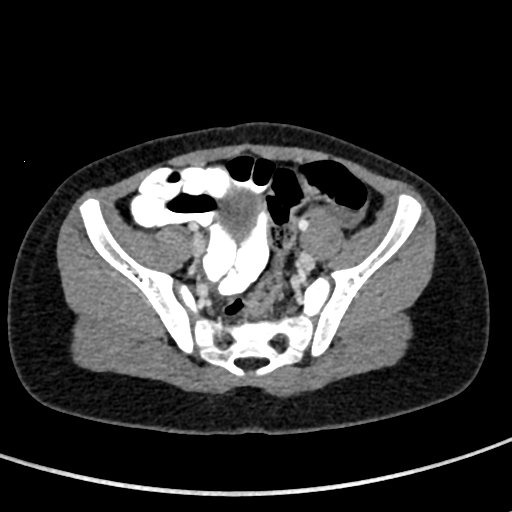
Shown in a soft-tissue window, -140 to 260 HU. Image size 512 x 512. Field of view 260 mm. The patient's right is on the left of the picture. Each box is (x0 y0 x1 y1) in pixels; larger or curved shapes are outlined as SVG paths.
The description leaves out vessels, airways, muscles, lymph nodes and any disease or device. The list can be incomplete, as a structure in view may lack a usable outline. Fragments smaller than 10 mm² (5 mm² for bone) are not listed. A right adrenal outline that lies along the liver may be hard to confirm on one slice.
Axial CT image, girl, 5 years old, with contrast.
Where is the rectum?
Outline M238 296L244 298L248 303L251 308L252 315L250 317H226L222 315V307L227 302Z.
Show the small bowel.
Outline M241 154L276 163L263 201L269 260L247 290L226 296L213 290L204 279L201 260L208 245V235L198 220L145 227L133 217L130 202L142 180L157 167L212 166Z with a hole M232 182L246 184L260 199L256 227L239 245L221 229L213 216L218 210L217 200Z.
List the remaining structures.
Bladder: outline M232 184L245 186L258 200V210L253 228L247 237L240 242L233 239L216 218V215L220 211L219 202L226 196L227 188Z
Large bowel: outline M324 158L343 162L366 181L371 202L359 222L350 228L323 217L309 216L308 209L312 204H302L296 214V243L285 260L277 295L266 311H257L248 292L272 260L266 204L272 176L283 164Z
Bone: outline M404 195L414 199L420 207L415 225L402 244L358 289L325 349L315 354L307 345L291 362L264 373L260 370L268 363L265 357H238L234 363L240 373L236 374L204 357L197 344L188 351L182 349L145 294L95 248L80 209L87 200H95L110 234L126 254L143 267L166 274L180 303L183 302L181 290L186 288L195 304L192 309H186L190 329L193 331L200 321L214 325L213 344L220 351H225L233 345L232 331L237 327L262 322L276 324L300 317L304 313L306 290L315 281L323 279L333 288L336 271L358 265L382 242L396 214L399 199Z with a hole M276 333L285 334L290 341L289 347L280 354L268 344Z
Body surface (skin): outline M252 120L306 126L359 144L417 173L452 204L478 248L489 293L487 349L470 384L457 395L412 413L366 425L292 435H181L135 429L67 415L36 400L21 383L12 363L6 307L20 244L49 197L80 168L124 148L207 126Z